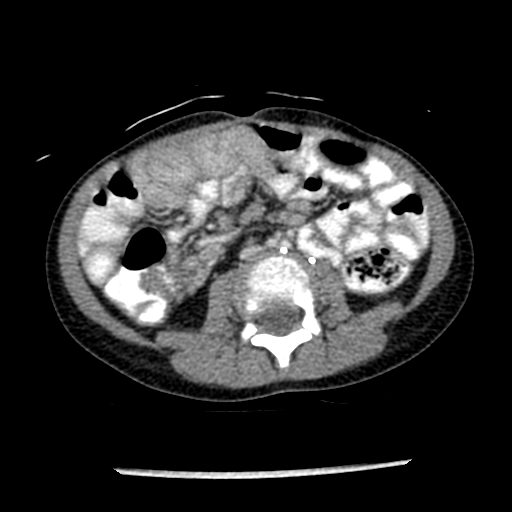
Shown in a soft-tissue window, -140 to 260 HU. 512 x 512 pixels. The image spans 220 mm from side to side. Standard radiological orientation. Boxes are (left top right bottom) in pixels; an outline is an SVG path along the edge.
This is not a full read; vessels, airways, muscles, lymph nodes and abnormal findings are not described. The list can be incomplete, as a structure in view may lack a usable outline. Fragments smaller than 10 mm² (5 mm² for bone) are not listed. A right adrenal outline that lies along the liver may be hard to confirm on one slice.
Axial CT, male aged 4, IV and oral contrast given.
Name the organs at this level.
Small intestine and large intestine.
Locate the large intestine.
Outline M147 227L164 230L168 248L167 265L177 287L175 302L166 321L151 326L135 322L107 298L104 292L107 281L121 266L123 247L139 230Z; outline M248 123L264 124L288 132L296 134L300 133L302 135L301 141L296 149L274 150L270 148L253 129L246 125Z; outline M332 138L353 140L360 143L367 150V157L359 163L348 166L340 165L327 160L322 155L318 143L321 139Z; outline M375 245H388L398 251L410 263L409 272L402 281L388 290L378 293L356 291L348 286L344 278L342 271L343 263L349 254Z.
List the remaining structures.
Small intestine: outline M234 126L252 132L266 149L275 154L296 152L302 147L306 134H318L316 146L321 159L337 168L353 169L366 163L373 154L420 190L428 219L427 246L412 261L389 242L372 243L347 251L336 269L325 257L298 250V228L326 214L341 200L364 199L369 192L340 193L331 186L322 202L296 198L284 203L270 188L257 181L250 185L244 201L231 207H214L204 218V223L189 229L177 245L171 244L168 236L184 228L188 217L178 210L147 212L120 244L115 268L101 287L94 285L82 265L78 241L88 201L101 181L122 162L137 154L190 136Z
Bones: outline M272 256H280L300 264L308 275L313 316L319 327L317 334L313 333L310 339L298 344L290 352L288 364L284 367L280 366L276 356L266 347L254 345L251 342L252 336L247 339L242 336V332L249 323L256 328V334L266 333L279 337L286 336L303 326L306 311L290 297L276 294L259 300L254 310L250 311L246 308L248 299L255 293L248 283L252 272L260 262Z
Skin surface: outline M284 105L327 112L395 144L416 159L453 200L471 239L473 276L467 297L449 326L419 354L371 379L338 389L287 393L240 403L200 402L157 391L120 373L83 348L66 330L55 311L45 271L50 226L74 183L130 139L170 118L197 110L250 113Z